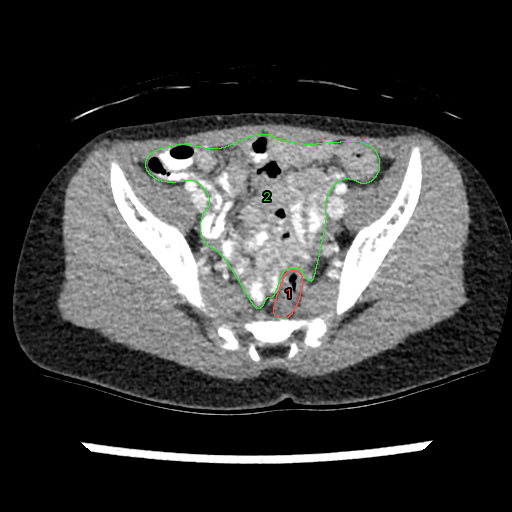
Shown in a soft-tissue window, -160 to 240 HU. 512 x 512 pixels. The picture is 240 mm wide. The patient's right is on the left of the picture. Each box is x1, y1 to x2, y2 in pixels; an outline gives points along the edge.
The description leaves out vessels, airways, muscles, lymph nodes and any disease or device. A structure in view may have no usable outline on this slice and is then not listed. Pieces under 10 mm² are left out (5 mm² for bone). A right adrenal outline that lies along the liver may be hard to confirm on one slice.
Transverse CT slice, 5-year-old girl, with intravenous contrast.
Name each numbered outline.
1: large intestine
2: small intestine
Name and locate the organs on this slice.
[{"structure": "small intestine", "location": ["outline [257, 134, 304, 144, 360, 141, 371, 146, 379, 158, 379, 170, 371, 181, 360, 183, 345, 178, 330, 190, 313, 279, 308, 280, 297, 268, 286, 269, 274, 295, 268, 297, 260, 308, 252, 304, 224, 258, 202, 238, 200, 221, 209, 204, 206, 191, 193, 180, 158, 180, 145, 167, 147, 156, 163, 147, 187, 143, 220, 148]"]},
{"structure": "large intestine", "location": ["outline [290, 270, 296, 270, 302, 276, 302, 287, 300, 296, 294, 310, 288, 317, 278, 317, 273, 313, 276, 295, 282, 281, 283, 275]"]},
{"structure": "skeleton", "location": ["outline [112, 163, 120, 168, 140, 203, 156, 218, 177, 229, 183, 236, 197, 264, 202, 306, 193, 304, 178, 291, 169, 274, 122, 217, 111, 189]", "x1=218 y1=327 x2=237 y2=349", "outline [316, 318, 323, 320, 326, 329, 323, 334, 317, 338, 320, 343, 319, 345, 314, 347, 307, 345, 305, 342, 308, 330, 308, 327, 306, 325, 302, 325, 294, 329, 285, 339, 277, 342, 263, 342, 257, 339, 253, 333, 245, 326, 246, 324, 259, 321, 265, 322, 280, 320, 304, 320, 310, 322]", "x1=249 y1=346 x2=259 y2=360", "outline [414, 148, 418, 149, 421, 164, 420, 193, 414, 210, 374, 276, 353, 304, 339, 314, 337, 312, 339, 277, 346, 254, 360, 230, 378, 220, 393, 203, 401, 188]"]},
{"structure": "outer skin contour", "location": ["outline [245, 112, 319, 114, 414, 126, 442, 139, 471, 163, 510, 222, 511, 239, 510, 301, 494, 345, 481, 364, 428, 385, 359, 403, 283, 403, 246, 411, 214, 412, 155, 403, 59, 375, 42, 368, 25, 353, 13, 323, 16, 269, 32, 213, 60, 168, 91, 139, 115, 128, 191, 116]"]}]